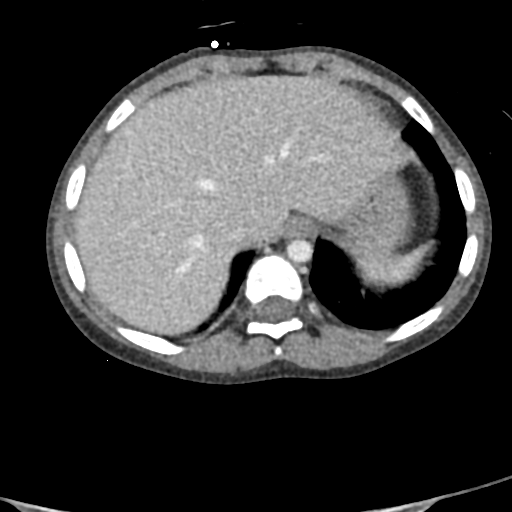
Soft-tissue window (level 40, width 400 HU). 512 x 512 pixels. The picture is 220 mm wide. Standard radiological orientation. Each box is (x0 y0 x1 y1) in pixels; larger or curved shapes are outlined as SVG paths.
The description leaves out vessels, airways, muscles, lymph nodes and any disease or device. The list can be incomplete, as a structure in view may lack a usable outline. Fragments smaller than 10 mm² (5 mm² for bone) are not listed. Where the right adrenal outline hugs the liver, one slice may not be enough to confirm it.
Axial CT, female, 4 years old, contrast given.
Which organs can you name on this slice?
Liver, right lung, spinal canal, esophagus, left lung, stomach and spleen.
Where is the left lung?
Outline M412 123H417L431 137L453 175L463 210L465 239L449 284L428 307L391 325L362 327L343 319L316 294L310 282L314 255L318 247L327 248L342 277L365 305L369 302L385 304L393 309L399 298L417 290L427 275L440 266L450 232L451 212L434 170L405 136Z.
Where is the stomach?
Outline M395 173L404 177L409 188L414 207V227L403 244L401 254L393 261L380 266L358 259L353 254L343 227L369 184L377 178Z.
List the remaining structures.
Liver: outline M225 76H299L348 88L363 97L381 117L403 150L406 165L371 180L349 217L341 224H327L303 212L292 213L284 220L277 240L245 247L232 254L221 296L199 325L178 335L149 333L114 316L92 297L76 241L78 206L103 148L133 113L172 90Z
Right lung: (226 254 250 301)
Spinal canal: (257 296 292 323)
Esophagus: (283 214 318 239)
Spleen: outline M431 240H434L435 243L424 254L415 272L408 279L399 283L391 285H377L371 283L364 277L357 263L360 261L375 267H384L399 260Z
Bones: outline M66 243H68L75 250L83 272L84 285L81 290L77 288L72 280L65 262L64 248Z; (66 166 85 208); (107 100 134 130); outline M119 328L152 335L161 338L170 344L182 349L177 353H160L134 343L125 337L119 331Z; (246 256 301 303); outline M295 318L301 322V326L297 329L289 330L276 338L267 333L248 331V325L251 322L278 324L285 321H290Z; outline M436 308L441 309L437 317L422 329L401 339H388L407 322Z; (402 97 431 131); (456 170 474 211); (460 236 477 275)
Skin surface: outline M200 46L258 51L290 46H329L347 50L398 74L435 109L471 159L483 185L491 218V245L483 282L475 300L454 327L432 343L359 375L337 379L290 376L222 385L180 379L123 361L95 345L76 326L58 297L46 255L48 212L60 173L88 125L123 86L163 60Z